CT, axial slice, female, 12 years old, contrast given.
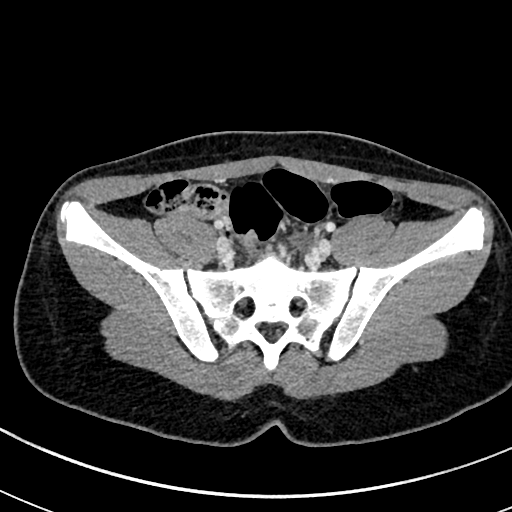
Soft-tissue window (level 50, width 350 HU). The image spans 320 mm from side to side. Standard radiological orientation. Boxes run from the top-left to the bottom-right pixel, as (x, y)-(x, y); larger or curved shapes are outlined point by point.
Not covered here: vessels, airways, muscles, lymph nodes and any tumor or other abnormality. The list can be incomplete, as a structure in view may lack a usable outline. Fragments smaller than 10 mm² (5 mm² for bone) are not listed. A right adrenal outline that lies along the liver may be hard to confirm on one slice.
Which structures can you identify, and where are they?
Large intestine: outline (276, 167) (287, 168) (318, 183) (329, 200) (330, 210) (323, 220) (312, 224) (286, 215) (273, 237) (255, 256) (248, 254) (234, 235) (227, 208) (219, 216) (203, 220) (184, 213) (156, 214) (142, 205) (146, 191) (169, 178) (183, 177) (189, 181) (213, 184) (223, 188) (228, 198) (235, 186) (259, 180) (263, 173); (329, 180)-(393, 219); about 40.4 cm² on this slice
Skeleton: outline (66, 202) (78, 202) (108, 236) (140, 260) (160, 270) (182, 270) (187, 293) (194, 301) (217, 353) (214, 360) (200, 359) (190, 350) (178, 334) (159, 294) (138, 271) (114, 255) (66, 239) (67, 222) (60, 216); outline (271, 256) (297, 271) (330, 272) (354, 267) (355, 274) (341, 311) (321, 333) (317, 349) (289, 341) (279, 353) (276, 365) (269, 369) (264, 363) (262, 349) (255, 342) (245, 339) (230, 344) (214, 329) (204, 307) (193, 296) (187, 271) (226, 272) (249, 268) with a hole (245, 295) (253, 298) (256, 309) (251, 317) (241, 321) (231, 310) (233, 304) with a hole (295, 295) (308, 303) (309, 310) (301, 317) (292, 317) (288, 311) (289, 301) with a hole (261, 320) (283, 320) (289, 327) (275, 343) (270, 344) (254, 327); outline (471, 208) (479, 210) (483, 217) (482, 247) (437, 258) (402, 277) (385, 293) (355, 343) (339, 359) (333, 359) (329, 353) (334, 333) (352, 296) (360, 268) (387, 268) (404, 262) (443, 237)
Outer skin contour: outline (229, 130) (319, 130) (348, 134) (460, 176) (480, 188) (510, 222) (511, 228) (510, 390) (427, 431) (370, 445) (338, 447) (300, 445) (276, 430) (230, 447) (186, 443) (92, 417) (42, 394) (29, 381) (18, 360) (13, 309) (30, 239) (51, 197) (71, 176) (90, 166) (182, 138)